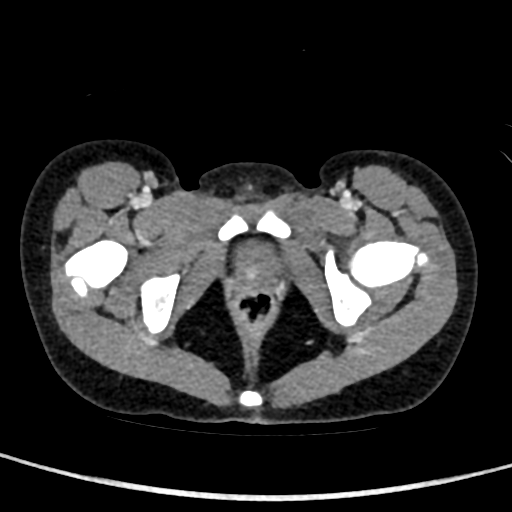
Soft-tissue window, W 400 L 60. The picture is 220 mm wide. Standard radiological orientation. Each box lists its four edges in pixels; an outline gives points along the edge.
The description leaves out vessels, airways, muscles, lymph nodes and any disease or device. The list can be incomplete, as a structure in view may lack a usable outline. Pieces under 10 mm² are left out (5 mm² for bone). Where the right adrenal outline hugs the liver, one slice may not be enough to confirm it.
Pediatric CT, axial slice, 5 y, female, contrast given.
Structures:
[{"structure": "urinary bladder", "location": ["left=232, top=239, right=283, bottom=277"]},
{"structure": "rectum", "location": ["left=234, top=289, right=274, bottom=348"]},
{"structure": "right proximal femur", "location": ["left=64, top=239, right=127, bottom=297"]},
{"structure": "left proximal femur", "location": ["outline (381, 241) (412, 244) (418, 247) (421, 253) (427, 255) (428, 261) (421, 266) (418, 266) (415, 262) (411, 271) (396, 281) (378, 287) (366, 286) (351, 275) (349, 262) (354, 252) (361, 246)"]},
{"structure": "other bones", "location": ["left=141, top=274, right=179, bottom=333", "left=218, top=215, right=247, bottom=240", "left=240, top=391, right=261, bottom=405", "outline (268, 211) (271, 211) (289, 227) (290, 233) (287, 237) (281, 238) (269, 232) (259, 230) (257, 228) (258, 222)", "outline (330, 250) (333, 253) (337, 269) (342, 274) (346, 274) (350, 281) (356, 287) (365, 292) (370, 299) (370, 304) (358, 316) (355, 322) (348, 326) (344, 326) (337, 321) (333, 311) (332, 298) (325, 276) (325, 260) (326, 255)"]},
{"structure": "outer skin contour", "location": ["outline (97, 139) (126, 139) (147, 144) (161, 152) (187, 180) (197, 179) (217, 167) (240, 162) (272, 164) (308, 179) (333, 156) (356, 149) (400, 152) (429, 166) (447, 183) (463, 208) (477, 258) (477, 289) (471, 322) (443, 381) (425, 400) (405, 411) (320, 425) (190, 423) (117, 413) (87, 401) (61, 378) (44, 350) (24, 290) (19, 242) (24, 207) (43, 168) (65, 149)"]}]